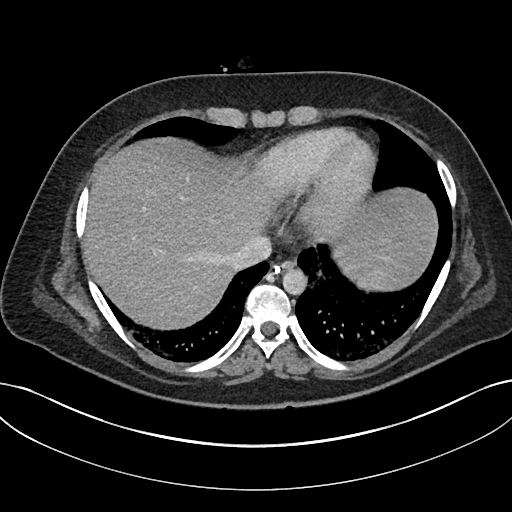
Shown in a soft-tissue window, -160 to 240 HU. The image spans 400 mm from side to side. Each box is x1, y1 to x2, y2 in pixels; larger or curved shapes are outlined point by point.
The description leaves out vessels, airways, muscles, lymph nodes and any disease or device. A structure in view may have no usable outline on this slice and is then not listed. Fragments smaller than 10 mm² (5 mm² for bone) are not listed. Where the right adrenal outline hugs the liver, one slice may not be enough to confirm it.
Pediatric CT, axial slice, boy aged 15, with contrast.
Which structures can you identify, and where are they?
- Liver: outline [159, 136, 180, 137, 222, 156, 259, 148, 253, 162, 253, 174, 275, 207, 266, 228, 271, 243, 270, 256, 235, 272, 217, 304, 203, 317, 191, 324, 169, 329, 140, 323, 120, 309, 98, 283, 85, 245, 89, 203, 104, 165, 119, 150]; outline [391, 187, 416, 189, 431, 201, 437, 217, 435, 245, 425, 269, 411, 284, 392, 291, 368, 291, 386, 286, 389, 280, 386, 271, 376, 267, 354, 282, 336, 265, 330, 245, 372, 194]; 215.0 cm²
- Right lung: outline [171, 118, 193, 118, 195, 120, 200, 120, 208, 124, 214, 124, 216, 126, 227, 126, 236, 131, 232, 137, 220, 143, 207, 143, 185, 135, 174, 135, 171, 133, 166, 135, 149, 135, 146, 137, 137, 136, 141, 130]; outline [263, 262, 268, 267, 256, 283, 250, 286, 243, 281, 239, 282, 243, 285, 243, 293, 237, 303, 237, 309, 241, 311, 241, 318, 232, 335, 211, 354, 203, 353, 199, 358, 191, 354, 187, 355, 188, 347, 185, 346, 186, 343, 184, 341, 178, 342, 172, 338, 171, 333, 186, 330, 204, 320, 216, 309, 234, 277, 239, 272]; 26.5 cm²
- Heart: outline [321, 128, 355, 131, 371, 146, 375, 157, 371, 183, 364, 200, 344, 227, 329, 239, 316, 237, 287, 215, 262, 187, 255, 169, 258, 157, 279, 141]; 58.0 cm²
- Spinal canal: x1=262 y1=321 x2=277 y2=335
- Esophagus: x1=270 y1=263 x2=284 y2=276
- Left lung: outline [379, 120, 413, 141, 435, 165, 449, 202, 451, 243, 422, 307, 405, 330, 399, 334, 391, 332, 371, 343, 357, 332, 355, 340, 362, 345, 359, 349, 341, 351, 336, 347, 324, 353, 310, 342, 298, 321, 296, 305, 305, 292, 320, 290, 322, 284, 331, 281, 332, 271, 338, 272, 364, 296, 401, 292, 422, 277, 438, 243, 438, 211, 425, 191, 410, 185, 391, 185, 381, 189, 374, 185, 382, 142, 373, 124]; 65.7 cm²
- Spleen: x1=358 y1=269 x2=387 y2=288; 2.7 cm²
- Bones: x1=76 y1=189 x2=88 y2=235; outline [90, 282, 94, 284, 101, 293, 111, 312, 121, 327, 123, 334, 131, 345, 117, 333, 98, 307, 90, 291]; outline [264, 285, 274, 286, 283, 292, 291, 312, 308, 342, 318, 352, 344, 366, 344, 369, 333, 369, 318, 363, 300, 347, 289, 325, 285, 329, 288, 337, 266, 357, 265, 352, 252, 337, 254, 333, 252, 324, 247, 327, 238, 346, 221, 362, 204, 370, 189, 371, 190, 368, 216, 354, 235, 334, 243, 318, 253, 316, 247, 307, 249, 296, 256, 287] with a hole [268, 319, 277, 322, 280, 326, 276, 342, 261, 340, 263, 336, 260, 332, 260, 324]; outline [446, 262, 449, 262, 449, 269, 443, 285, 428, 312, 421, 322, 418, 324, 428, 297]; outline [439, 161, 447, 168, 455, 186, 455, 201, 453, 205, 450, 201, 446, 187, 438, 169]
- Skin surface: outline [242, 67, 257, 72, 353, 72, 376, 76, 417, 92, 447, 114, 473, 146, 510, 212, 511, 332, 373, 393, 334, 403, 282, 409, 218, 409, 157, 399, 75, 367, 14, 335, 0, 317, 1, 274, 40, 185, 77, 128, 113, 99, 145, 84, 178, 76, 229, 72]